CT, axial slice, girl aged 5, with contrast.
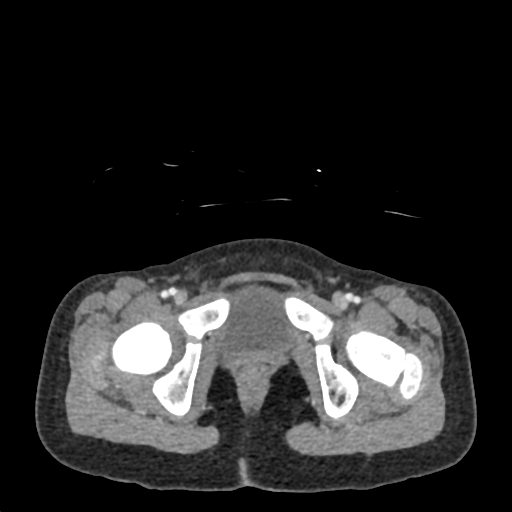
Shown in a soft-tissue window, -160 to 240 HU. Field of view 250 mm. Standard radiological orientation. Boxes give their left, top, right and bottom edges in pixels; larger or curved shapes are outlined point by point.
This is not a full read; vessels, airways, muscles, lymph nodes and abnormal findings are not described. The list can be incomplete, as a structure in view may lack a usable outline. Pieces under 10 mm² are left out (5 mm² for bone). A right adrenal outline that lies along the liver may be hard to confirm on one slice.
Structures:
| Organ or tissue | Where |
|---|---|
| Right proximal femur | left=112, top=323, right=170, bottom=372; 5.5 cm² |
| Urinary bladder | outline (246, 287) (268, 288) (281, 298) (291, 332) (289, 344) (284, 350) (251, 356) (227, 355) (221, 351) (220, 336) (230, 313) (232, 298) (238, 290); 9.5 cm² |
| Rectum | left=240, top=364, right=265, bottom=394; 1.4 cm² |
| Uterus and cervix | left=242, top=357, right=261, bottom=363 |
| Left proximal femur | outline (361, 332) (377, 334) (401, 347) (406, 354) (412, 354) (419, 360) (421, 378) (418, 389) (413, 396) (407, 398) (401, 392) (401, 384) (404, 379) (403, 371) (393, 383) (388, 385) (367, 375) (351, 361) (346, 350) (348, 339) (352, 335); 6.9 cm² |
| Other bones | outline (190, 342) (201, 345) (199, 360) (193, 382) (189, 409) (182, 415) (176, 415) (170, 412) (160, 402) (153, 392) (153, 387) (158, 379) (169, 373) (183, 358) (186, 352) (186, 345); left=179, top=299, right=228, bottom=338; outline (292, 297) (297, 298) (310, 305) (331, 322) (331, 328) (325, 337) (317, 340) (309, 331) (303, 330) (292, 323) (288, 317) (285, 306) (286, 300); outline (322, 344) (329, 346) (329, 352) (333, 361) (349, 372) (357, 383) (357, 395) (352, 406) (345, 414) (337, 418) (329, 415) (324, 407) (315, 350) (316, 346) |
| Skin surface | outline (249, 238) (298, 242) (340, 262) (426, 286) (447, 300) (467, 342) (476, 402) (473, 440) (456, 463) (429, 475) (354, 491) (165, 491) (82, 473) (61, 463) (46, 449) (36, 427) (36, 388) (50, 322) (65, 295) (81, 281) (97, 274) (161, 264) (209, 246) |